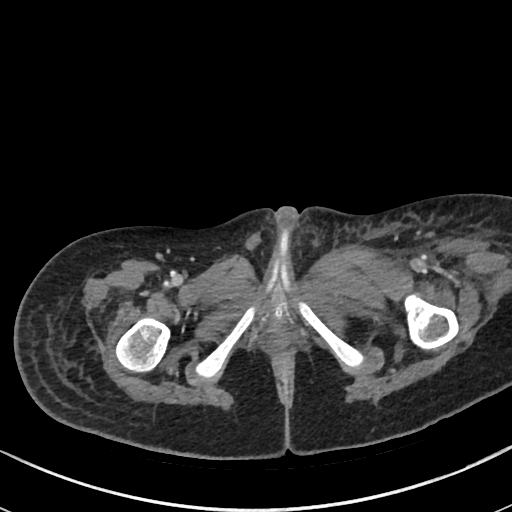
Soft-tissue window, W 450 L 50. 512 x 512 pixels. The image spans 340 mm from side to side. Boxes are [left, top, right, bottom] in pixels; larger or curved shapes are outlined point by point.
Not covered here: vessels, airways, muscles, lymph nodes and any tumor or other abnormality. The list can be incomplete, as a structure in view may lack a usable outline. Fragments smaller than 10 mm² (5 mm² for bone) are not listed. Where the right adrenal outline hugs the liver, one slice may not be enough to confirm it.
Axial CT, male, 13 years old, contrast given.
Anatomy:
- Right proximal femur: outline 142,319 153,319 166,326 170,332 159,361 154,367 147,371 137,371 124,366 119,361 116,354 116,348 121,337
- Left proximal femur: outline 411,295 416,296 433,306 450,310 457,321 457,331 454,336 448,341 430,349 425,349 415,344 411,340 408,314 405,307 405,301
- Other bones: outline 250,309 253,311 253,316 250,322 230,348 219,369 210,376 201,375 196,369 197,366 227,338 246,312; outline 302,304 306,305 333,334 361,355 361,360 358,364 349,365 342,360 320,333 304,317 300,309 300,306
- Outer skin contour: outline 450,194 511,197 511,386 417,433 367,447 316,455 237,461 189,459 138,449 63,425 34,401 22,381 14,354 14,324 22,298 44,265 64,247 84,236 128,226 206,228 251,210 268,208 324,207 351,214 372,214